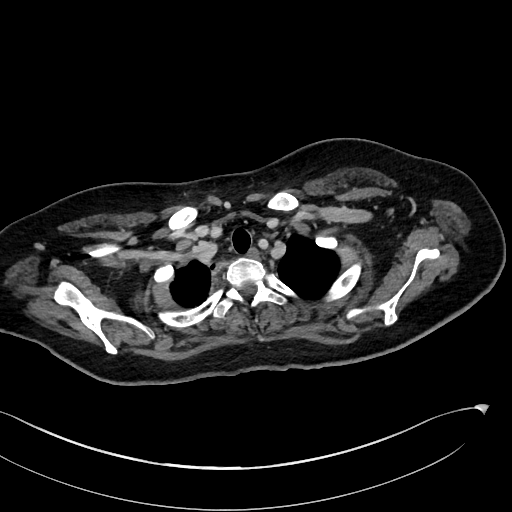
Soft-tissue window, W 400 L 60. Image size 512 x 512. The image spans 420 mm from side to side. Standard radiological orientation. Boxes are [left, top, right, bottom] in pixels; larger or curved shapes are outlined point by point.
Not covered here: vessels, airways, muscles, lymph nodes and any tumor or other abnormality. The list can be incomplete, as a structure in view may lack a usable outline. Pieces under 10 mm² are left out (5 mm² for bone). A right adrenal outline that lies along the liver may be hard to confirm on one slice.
Pediatric CT, axial slice, 15 y, male, contrast given.
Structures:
- Right lung: [170, 260, 210, 307]
- Spinal canal: [239, 283, 256, 299]
- Esophagus: [249, 247, 258, 258]
- Left lung: outline 294,236 306,238 314,242 318,248 330,250 337,258 339,265 333,280 316,297 299,295 280,278 278,273 278,265 286,253 288,241
- Bones: outline 62,282 71,284 88,299 94,307 131,318 149,328 153,332 153,338 151,338 143,329 132,323 119,319 103,317 100,320 100,329 105,338 116,350 115,353 107,351 103,340 83,323 77,311 70,305 58,303 54,298 54,294; [154, 265, 173, 281]; outline 219,290 221,290 221,295 218,301 221,302 226,300 231,303 227,310 219,316 215,316 212,310 201,320 190,325 181,327 170,325 163,321 160,317 161,313 184,312 196,308; [169, 207, 196, 230]; [226, 288, 241, 300]; outline 241,258 254,260 262,265 265,272 261,278 262,283 266,288 282,296 284,298 283,303 261,300 255,305 252,305 254,296 257,292 256,281 254,279 248,278 244,279 239,285 230,282 227,278 228,268 232,263; outline 272,274 289,288 293,294 286,294 272,287 267,278 267,276; [268, 192, 297, 210]; [316, 237, 337, 247]; outline 354,265 358,265 360,269 359,275 354,285 348,292 341,297 332,298 330,291 332,286 344,272; [348, 309, 361, 317]; outline 421,249 436,249 438,250 439,255 436,258 424,258 417,265 412,280 402,291 395,304 394,312 396,319 393,322 386,324 384,320 385,311 379,306 390,300 407,282 414,267 416,256
- Skin surface: outline 332,138 378,142 414,156 442,162 466,174 493,210 505,241 503,268 491,289 466,311 434,331 377,357 314,369 262,369 163,385 107,383 76,369 32,341 0,332 1,228 67,196 96,186 120,182 188,182 246,172 303,146